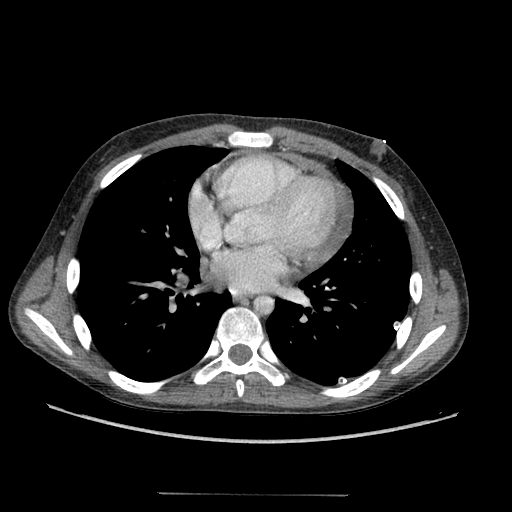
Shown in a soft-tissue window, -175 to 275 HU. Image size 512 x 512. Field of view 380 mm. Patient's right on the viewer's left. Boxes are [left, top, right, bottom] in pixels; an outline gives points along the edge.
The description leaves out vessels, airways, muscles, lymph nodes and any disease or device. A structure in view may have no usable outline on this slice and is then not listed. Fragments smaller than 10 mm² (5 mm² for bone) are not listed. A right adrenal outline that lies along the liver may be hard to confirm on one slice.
Transverse CT slice, male aged 15, with intravenous and oral contrast.
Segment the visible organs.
- Right lung: outline 181,146 226,150 220,159 193,180 187,192 187,219 199,254 199,278 191,282 190,276 178,265 169,269 171,278 168,281 128,279 122,283 163,293 168,290 167,311 170,314 178,309 179,295 185,299 200,294 228,293 231,304 219,316 205,352 191,366 161,379 140,381 119,371 102,354 80,312 78,246 90,210 105,189 149,156 with a hole 166,224 170,227 169,238 163,234 with a hole 174,244 182,247 188,256 179,256 173,250 with a hole 144,291 149,291 151,295 145,300 129,304 with a hole 163,321 166,322 163,330 160,326 155,327
- Heart: outline 245,152 275,153 299,160 327,176 337,190 336,216 327,240 298,273 273,290 239,291 207,285 201,276 200,253 188,220 188,194 198,178 230,156
- Spinal canal: outline 236,343 246,344 252,351 251,357 245,363 234,363 229,357 229,350
- Esophagus: [232, 292, 250, 300]
- Left lung: outline 338,162 361,173 379,191 403,229 409,245 411,269 407,283 409,300 403,316 391,324 395,334 386,351 362,373 339,375 334,383 325,385 293,371 276,354 266,322 278,300 298,304 312,314 317,313 313,301 299,285 337,253 354,229 354,196 340,174 with a hole 325,277 330,278 329,285 337,286 334,290 324,292 323,287 317,285 with a hole 327,297 336,297 342,301 328,302 325,299 with a hole 348,301 355,303 358,308 355,310 347,303 with a hole 324,304 332,310 323,312 321,307 with a hole 302,313 308,316 304,324 297,320
- Skeleton: outline 27,310 36,312 45,318 53,326 61,340 71,350 71,354 66,353 49,336 45,334 26,313; outline 73,259 78,263 79,275 76,286 70,292 68,290 66,283 66,274 68,265 70,261; outline 76,315 78,315 84,321 89,331 90,341 89,346 87,348 82,345 75,331 73,320; outline 136,155 140,156 128,168 105,186 103,187 101,185 101,181 112,168 124,160; outline 110,372 116,372 137,382 163,383 155,391 151,393 132,392 116,384 110,377; outline 233,308 247,309 257,317 263,338 256,352 264,359 261,346 265,342 268,343 277,360 273,365 283,376 282,384 274,385 256,371 245,374 222,371 203,384 195,382 196,374 223,352 220,344 215,355 205,357 212,341 218,339 218,327 222,317 with a hole 236,343 246,344 252,351 251,358 240,366 228,358 229,348; outline 235,132 265,133 268,134 271,138 271,142 267,146 258,147 234,145 230,142 229,138; [236, 380, 244, 396]; outline 374,370 379,371 376,379 372,384 359,393 345,397 335,397 324,393 328,389 341,387; outline 375,178 388,186 396,195 403,208 402,218 399,217 392,209 375,182; outline 442,325 445,326 445,329 431,344 409,361 399,371 396,373 391,372 396,366 405,361 415,351 424,337 429,332; outline 407,318 411,320 411,328 405,342 402,346 398,347 398,325 401,324; outline 415,273 418,273 422,280 421,296 417,302 414,301 410,293 410,279 412,275
- Outer skin contour: outline 190,114 322,122 377,138 403,160 427,192 451,237 467,290 465,336 456,354 440,372 396,399 351,413 246,415 219,411 151,411 122,405 91,391 52,367 17,337 8,312 12,291 82,165 103,144 125,130